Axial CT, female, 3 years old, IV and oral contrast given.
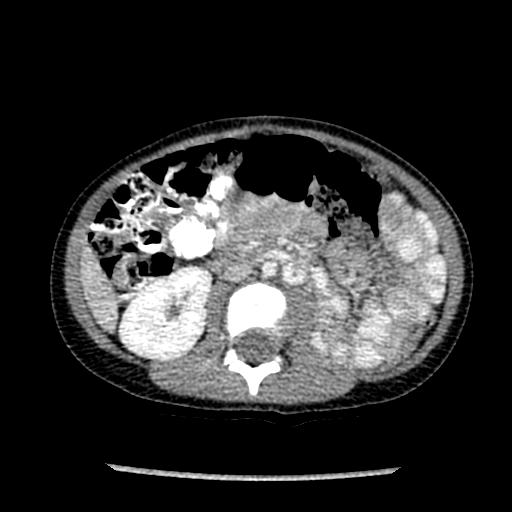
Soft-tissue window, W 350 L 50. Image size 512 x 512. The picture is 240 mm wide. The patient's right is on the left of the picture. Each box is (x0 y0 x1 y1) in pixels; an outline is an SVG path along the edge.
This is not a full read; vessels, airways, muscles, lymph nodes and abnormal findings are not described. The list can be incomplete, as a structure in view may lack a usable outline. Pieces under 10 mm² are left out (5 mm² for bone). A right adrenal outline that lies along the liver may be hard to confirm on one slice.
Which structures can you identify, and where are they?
Liver: outline M83 245L88 248L93 256L115 301L117 319L115 329L112 333L108 332L99 324L90 310L82 291L79 277V260Z
Small intestine: outline M234 155L236 158L229 173L231 178L222 193L228 205L265 197L299 205L323 218L322 236L331 244L377 246L385 237L389 206L397 196H404L430 217L447 265L445 291L434 317H417L407 324L408 351L400 362L388 369L366 371L328 361L312 344L316 314L314 286L288 285L273 260L256 264L237 262L215 273L204 264L178 265L163 251H145L139 247L138 237L148 220L163 205L166 183L175 169L212 170Z
Large intestine: outline M261 132L308 134L333 149L354 155L362 164L386 175L395 190L383 210L381 239L370 243L333 241L326 234L324 213H318L303 203L285 201L275 194L251 195L235 203L228 202L226 191L242 157L237 151L211 166L184 162L167 172L156 209L134 237V246L139 253L165 256L173 267L143 282L122 306L87 237L93 217L111 191L138 164L163 152L205 140Z; (408 319 435 342)
Right kidney: outline M194 266L208 270L212 278L204 302V326L189 350L173 359L155 360L125 347L118 336V327L134 297L154 280Z
Skeleton: outline M232 350L240 361L251 368H256L266 362L276 361L279 365V369L276 372L269 373L266 375L258 384L256 393L252 394L250 392L248 383L245 378L240 373L230 370L228 368V363H224L228 352Z; (228 283 285 336)
Outer skin contour: outline M246 116L315 120L359 133L418 169L441 192L457 215L472 257L473 284L469 309L459 337L446 359L427 380L409 393L376 405L305 414L196 410L149 401L119 389L84 367L65 344L51 305L50 268L58 232L79 194L117 161L174 132L203 122Z